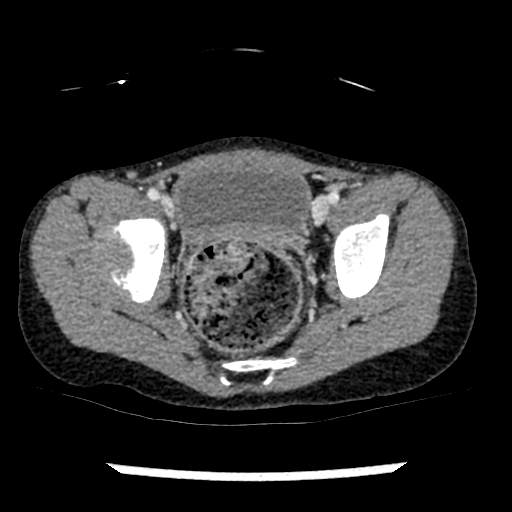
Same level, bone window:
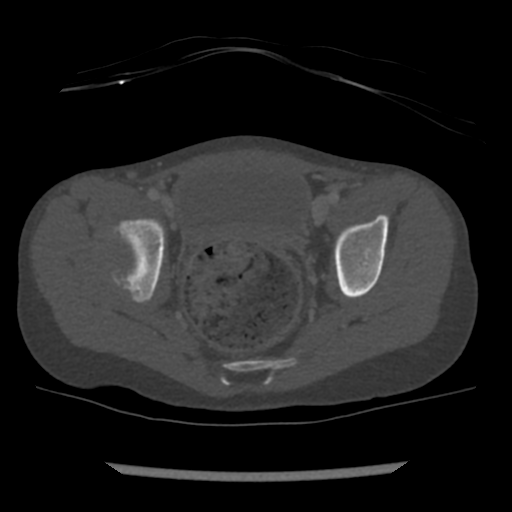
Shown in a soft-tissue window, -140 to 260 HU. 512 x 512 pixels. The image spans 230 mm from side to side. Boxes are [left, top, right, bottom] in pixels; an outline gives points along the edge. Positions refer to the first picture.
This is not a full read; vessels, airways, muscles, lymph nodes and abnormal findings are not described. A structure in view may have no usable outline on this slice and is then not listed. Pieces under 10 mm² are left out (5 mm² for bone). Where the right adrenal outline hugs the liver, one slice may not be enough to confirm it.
Transverse CT slice, 5-year-old girl, contrast-enhanced.
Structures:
| Label | Position |
|---|---|
| Urinary bladder | outline 230,160 274,161 298,172 310,188 305,226 288,236 227,236 201,244 190,242 176,217 174,184 188,170 |
| Rectum | outline 229,238 253,239 271,246 293,264 301,279 303,301 297,323 283,340 267,349 249,353 227,353 215,349 195,332 180,303 181,280 192,254 209,243 |
| Uterus and cervix | [270, 235, 302, 249] |
| Skeleton | outline 139,218 156,220 164,231 164,257 160,274 153,294 148,300 142,302 132,299 131,293 123,287 123,283 117,284 113,278 113,275 117,279 125,277 133,267 134,262 131,247 118,231 114,231 114,228 123,220; [220, 377, 229, 385]; [223, 358, 295, 370]; outline 379,214 385,214 388,217 385,255 379,277 368,292 359,297 349,298 342,293 336,277 334,248 337,237 345,228 369,222 |
| Outer skin contour | outline 238,136 272,138 344,158 405,168 427,178 451,199 467,233 475,276 476,308 468,338 445,370 415,389 386,397 332,405 216,411 164,403 122,387 71,385 41,365 26,343 18,316 20,241 28,217 39,200 56,185 85,172 133,164 199,143 |